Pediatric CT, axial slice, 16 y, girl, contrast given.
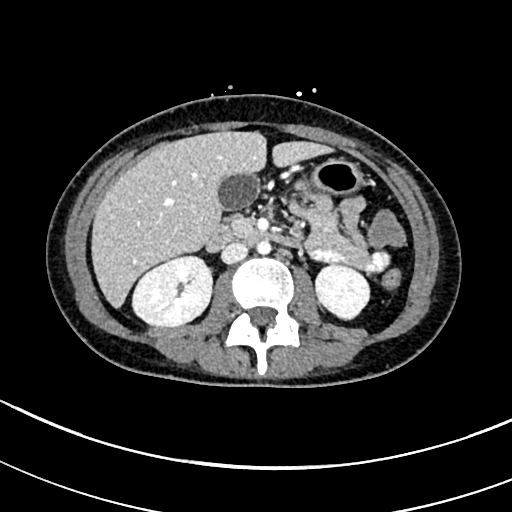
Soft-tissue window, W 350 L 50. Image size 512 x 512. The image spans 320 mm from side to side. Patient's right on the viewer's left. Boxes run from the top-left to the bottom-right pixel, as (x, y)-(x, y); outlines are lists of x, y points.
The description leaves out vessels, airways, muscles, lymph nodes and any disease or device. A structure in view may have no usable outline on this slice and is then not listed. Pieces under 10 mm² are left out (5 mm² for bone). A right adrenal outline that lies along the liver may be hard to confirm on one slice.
Anatomy:
Liver: outline (216, 132) (261, 134) (266, 140) (264, 166) (257, 171) (234, 170) (223, 174) (213, 188) (220, 218) (202, 246) (145, 269) (133, 281) (119, 307) (115, 308) (98, 283) (91, 256) (94, 218) (104, 195) (121, 175) (157, 148) (175, 140); (272, 141)-(334, 167)
Right kidney: outline (188, 255) (201, 258) (211, 274) (212, 292) (202, 312) (187, 323) (171, 327) (152, 325) (138, 317) (132, 307) (132, 295) (140, 278) (157, 266)
Duodenum: outline (222, 222) (228, 225) (233, 235) (238, 239) (248, 238) (257, 229) (259, 229) (274, 234) (297, 238) (301, 241) (302, 246) (301, 248) (290, 247) (271, 239) (264, 238) (257, 242) (253, 247) (248, 247) (239, 241) (232, 241) (225, 244) (216, 252) (209, 252) (205, 248) (205, 246) (217, 227)
Gallbladder: (215, 172)-(260, 210)
Pancreas: (230, 217)-(255, 237)
Small intestine: outline (301, 177) (307, 177) (318, 192) (331, 196) (335, 206) (348, 195) (363, 195) (366, 206) (359, 214) (357, 228) (370, 253) (385, 249) (391, 255) (391, 262) (378, 275) (366, 275) (346, 264) (315, 261) (308, 256) (304, 241) (311, 231) (310, 223) (305, 217) (292, 213) (287, 204) (288, 190)
Stomach: (312, 159)-(362, 194)
Left kidney: (315, 265)-(369, 319)
Large intestine: (367, 208)-(406, 250); (381, 268)-(401, 290)
Skeleton: outline (263, 258) (280, 262) (291, 276) (293, 294) (286, 305) (286, 311) (298, 325) (299, 344) (269, 346) (265, 350) (267, 366) (261, 374) (258, 372) (256, 351) (250, 345) (228, 345) (226, 341) (232, 324) (243, 313) (248, 315) (249, 322) (257, 330) (259, 340) (263, 343) (266, 342) (267, 331) (276, 325) (275, 317) (278, 311) (274, 307) (255, 305) (244, 308) (232, 289) (238, 269) (250, 260)
Outer skin contour: outline (252, 94) (296, 98) (324, 106) (364, 124) (394, 144) (429, 179) (443, 199) (455, 225) (461, 250) (459, 290) (441, 330) (422, 351) (400, 367) (369, 379) (324, 387) (221, 387) (188, 383) (136, 373) (111, 363) (93, 351) (62, 314) (48, 281) (46, 238) (62, 193) (86, 161) (119, 132) (141, 120) (211, 96)